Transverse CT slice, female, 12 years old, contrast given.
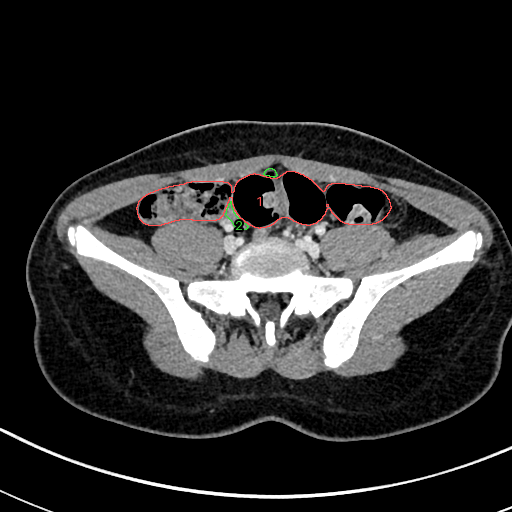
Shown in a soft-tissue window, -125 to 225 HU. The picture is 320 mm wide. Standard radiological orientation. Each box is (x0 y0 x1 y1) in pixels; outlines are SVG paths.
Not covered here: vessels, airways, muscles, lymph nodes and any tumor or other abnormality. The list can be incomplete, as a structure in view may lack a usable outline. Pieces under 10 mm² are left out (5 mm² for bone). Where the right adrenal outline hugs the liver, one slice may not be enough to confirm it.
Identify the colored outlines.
1: large intestine
2: small intestine
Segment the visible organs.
Large intestine at outline M286 171L303 174L323 191L331 183L378 188L386 194L391 208L382 220L372 224L344 223L328 208L320 220L310 225L282 217L260 228L239 217L231 197L223 215L216 220L180 219L148 225L137 214L138 201L161 188L191 181H223L231 185L232 192L236 182L249 174L276 178Z. Small intestine at outline M230 201L235 214L248 226L246 229H236L232 222L225 215L226 209Z; (263 168 277 177). The bones are at outline M78 226L86 229L107 248L133 264L178 281L184 301L200 315L215 338L206 361L195 359L186 351L165 304L147 284L112 263L78 253L76 245L72 244L68 237V230L71 227L75 230Z; outline M296 269L304 275L347 278L352 284L351 293L340 298L317 317L310 311L297 314L294 309L283 325L280 324V318L293 296L290 291L251 290L245 293L259 317L258 324L246 309L243 315L238 316L229 312L218 313L188 295V287L193 282L232 281L245 272L272 278Z; (236 250 250 265); (265 321 275 345); outline M468 231L481 235V244L474 250L471 260L446 263L424 270L390 288L364 320L351 356L336 367L326 365L324 338L337 315L351 303L362 278L413 265L448 246Z. Skin surface at outline M227 120L322 122L370 134L457 180L492 210L510 236L511 328L499 372L477 401L437 425L383 440L329 441L275 422L260 423L219 437L189 439L145 433L99 419L74 407L51 387L34 352V314L26 282L30 246L48 210L72 183L89 172L172 134Z.